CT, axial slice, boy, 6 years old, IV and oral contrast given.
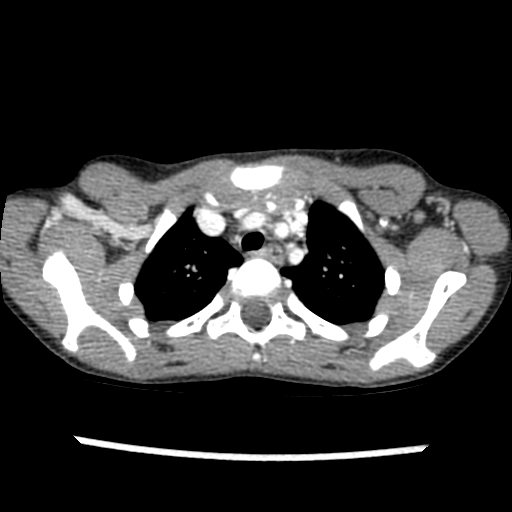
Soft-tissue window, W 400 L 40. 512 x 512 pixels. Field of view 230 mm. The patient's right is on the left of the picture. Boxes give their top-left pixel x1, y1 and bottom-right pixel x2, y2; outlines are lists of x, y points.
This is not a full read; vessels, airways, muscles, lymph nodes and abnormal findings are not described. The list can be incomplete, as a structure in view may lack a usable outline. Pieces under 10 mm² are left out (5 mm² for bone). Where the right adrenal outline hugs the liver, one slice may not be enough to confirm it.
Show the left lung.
Outline [318, 200, 332, 205, 354, 224, 381, 264, 383, 288, 367, 319, 345, 324, 324, 319, 301, 301, 292, 281, 281, 272, 284, 267, 298, 265, 307, 254, 308, 214].
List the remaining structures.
Right lung: outline [187, 210, 191, 211, 203, 234, 225, 240, 242, 259, 227, 270, 224, 283, 202, 308, 180, 319, 152, 320, 146, 315, 135, 292, 135, 283, 157, 243]
Spinal canal: x1=242 y1=299 x2=269 y2=328
Esophagus: x1=262 y1=243 x2=284 y2=261
Bones: outline [59, 251, 73, 266, 86, 303, 96, 314, 127, 338, 133, 346, 135, 355, 132, 360, 128, 359, 120, 344, 110, 334, 96, 325, 87, 325, 78, 334, 76, 338, 77, 349, 74, 351, 63, 344, 68, 325, 67, 315, 57, 289, 46, 281, 42, 275, 47, 259]; x1=118 y1=282 x2=133 y2=305; x1=129 y1=318 x2=148 y2=337; outline [167, 209, 175, 216, 175, 220, 156, 241, 151, 249, 147, 252, 145, 250, 146, 245, 156, 228, 158, 220]; outline [217, 295, 220, 296, 223, 304, 201, 325, 199, 330, 182, 336, 171, 336, 167, 333, 167, 331, 175, 324, 189, 318, 205, 308]; outline [232, 302, 236, 302, 240, 307, 240, 319, 251, 333, 262, 332, 272, 319, 271, 307, 277, 303, 281, 304, 282, 310, 288, 318, 303, 324, 305, 329, 303, 338, 297, 339, 288, 334, 277, 334, 261, 344, 256, 341, 251, 343, 232, 331, 222, 333, 215, 338, 210, 337, 207, 330, 208, 323, 211, 320, 224, 315, 229, 310]; x1=231 y1=166 x2=282 y2=190; x1=232 y1=258 x2=280 y2=296; outline [291, 294, 293, 294, 309, 311, 323, 320, 339, 327, 344, 331, 347, 336, 342, 340, 333, 340, 326, 338, 318, 333, 315, 333, 307, 323, 289, 307, 287, 301]; x1=340 y1=201 x2=362 y2=228; x1=366 y1=314 x2=387 y2=336; outline [448, 271, 462, 273, 466, 280, 463, 285, 446, 299, 427, 330, 425, 346, 434, 354, 433, 359, 424, 365, 415, 366, 406, 358, 398, 357, 377, 369, 373, 369, 370, 366, 370, 362, 376, 353, 382, 347, 413, 328, 421, 319, 427, 309, 436, 281, 443, 273]; x1=385 y1=266 x2=400 y2=294
Skin surface: outline [282, 148, 375, 148, 397, 152, 438, 180, 489, 198, 510, 216, 510, 293, 482, 332, 447, 366, 421, 379, 376, 388, 322, 387, 251, 377, 163, 385, 130, 383, 95, 376, 72, 367, 49, 350, 2, 300, 1, 208, 15, 193, 61, 183, 86, 163, 101, 156, 127, 155, 171, 162, 211, 154]